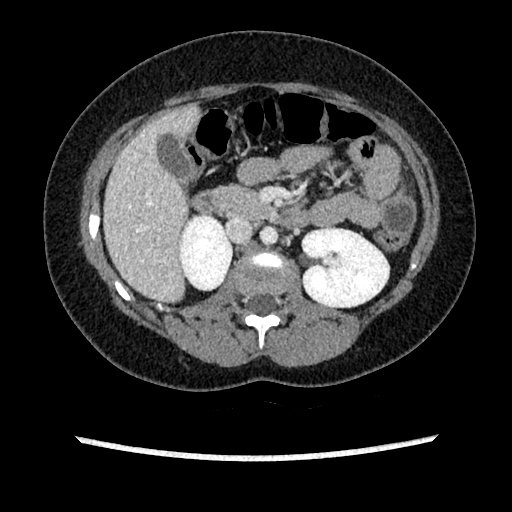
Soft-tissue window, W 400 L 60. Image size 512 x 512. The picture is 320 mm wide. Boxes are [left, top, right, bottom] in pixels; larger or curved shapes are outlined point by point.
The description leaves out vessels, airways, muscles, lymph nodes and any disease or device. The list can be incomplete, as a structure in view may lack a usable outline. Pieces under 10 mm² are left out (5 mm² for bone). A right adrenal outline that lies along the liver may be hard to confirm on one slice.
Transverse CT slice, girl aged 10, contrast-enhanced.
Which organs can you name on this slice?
Liver, gallbladder, right kidney, large intestine, duodenum, pancreas, small intestine, spinal canal and left kidney.
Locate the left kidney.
Outline 320,228 353,230 383,254 389,264 389,275 379,293 353,307 325,305 306,293 303,274 307,268 319,265 321,261 307,255 301,243 308,232.
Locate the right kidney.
Outline 196,214 208,214 215,218 222,226 232,247 231,261 223,281 219,286 210,290 199,289 187,279 179,258 182,231 188,219.
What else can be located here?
Liver: outline 188,104 197,104 200,108 185,140 171,129 160,130 154,139 155,161 177,182 188,206 177,244 183,296 176,302 163,302 135,289 113,264 104,237 103,201 112,167 130,140 156,117
Gallbladder: [155, 131, 194, 188]
Large intestine: [186, 106, 233, 181]; outline 285,92 308,94 362,112 375,122 377,130 373,134 337,144 322,141 312,144 291,143 267,127 259,136 244,130 241,112 247,102; outline 379,227 398,236 408,234 409,238 401,248 394,253 388,255 375,243 372,238 373,232 375,229
Duodenum: [189, 186, 223, 217]
Pancreas: [220, 184, 271, 220]
Small intestine: outline 319,143 334,147 336,149 334,155 302,173 293,174 287,172 275,180 265,181 252,186 241,184 236,177 236,167 243,159 257,156 279,157 288,147 300,145 314,146; outline 368,136 389,144 399,156 399,191 412,196 417,203 413,229 409,233 396,234 380,225 371,229 349,219 332,226 281,225 278,217 283,210 292,207 306,209 321,198 349,191 360,184 360,175 346,148 353,141
Spinal canal: [247, 292, 277, 315]
Bones: [89, 214, 99, 237]; [115, 281, 130, 299]; outline 250,314 254,314 260,317 265,317 270,314 273,314 277,316 280,320 277,325 270,326 264,332 263,344 261,347 259,343 260,337 258,330 254,326 248,325 245,322 246,316; [252, 252, 281, 267]
Skin surface: outline 240,30 269,30 321,38 376,61 414,92 438,118 457,147 467,172 475,212 475,245 467,277 456,301 433,331 408,353 388,365 343,383 298,387 256,381 213,391 185,391 151,383 116,366 85,337 64,308 50,277 43,223 46,183 56,153 77,118 102,91 142,61 190,40